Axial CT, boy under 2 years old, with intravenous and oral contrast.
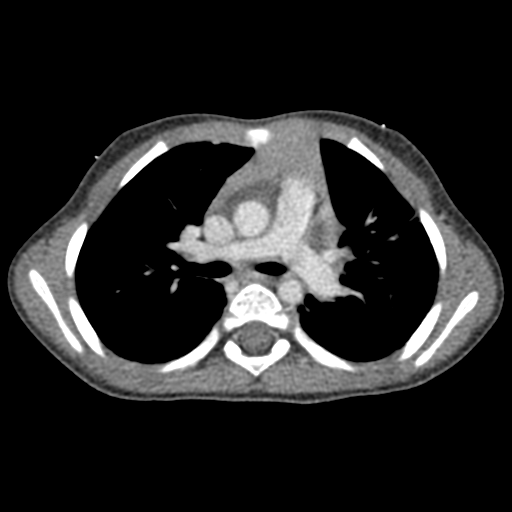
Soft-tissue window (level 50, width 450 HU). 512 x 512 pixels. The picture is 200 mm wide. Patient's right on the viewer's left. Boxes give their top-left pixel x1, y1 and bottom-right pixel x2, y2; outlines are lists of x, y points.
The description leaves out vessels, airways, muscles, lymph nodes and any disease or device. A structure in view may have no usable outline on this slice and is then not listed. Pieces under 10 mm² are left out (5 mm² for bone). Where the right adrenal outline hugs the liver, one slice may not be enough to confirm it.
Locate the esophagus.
At x1=238 y1=269 x2=268 y2=285.
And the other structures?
Right lung: outline [196, 142, 232, 144, 252, 150, 249, 158, 225, 178, 201, 221, 185, 224, 177, 238, 165, 245, 186, 262, 227, 264, 229, 272, 213, 279, 223, 289, 225, 304, 208, 332, 186, 353, 157, 362, 129, 359, 108, 347, 88, 319, 76, 289, 78, 257, 92, 226, 140, 171, 171, 149]
Thymus: outline [296, 135, 310, 136, 317, 141, 327, 193, 327, 198, 321, 205, 315, 179, 306, 171, 288, 168, 240, 186, 221, 205, 211, 211, 206, 211, 226, 179, 245, 165, 257, 150, 275, 140]; x1=322 y1=217 x2=342 y2=246
Spinal canal: x1=237 y1=322 x2=272 y2=353
Left lung: outline [323, 140, 337, 142, 362, 156, 385, 176, 422, 226, 437, 263, 435, 293, 429, 308, 399, 347, 377, 359, 357, 361, 338, 355, 316, 341, 300, 321, 299, 309, 308, 295, 322, 303, 332, 303, 350, 295, 362, 297, 341, 280, 347, 273, 346, 266, 358, 257, 351, 246, 338, 244, 346, 227, 332, 204, 320, 149]
Bones: outline [31, 270, 35, 270, 46, 283, 62, 320, 78, 341, 81, 346, 81, 351, 75, 349, 67, 340, 54, 314, 34, 288, 29, 275]; x1=65 y1=224 x2=86 y2=275; outline [71, 298, 77, 303, 94, 331, 102, 355, 93, 350, 80, 333, 69, 308, 69, 301]; outline [158, 142, 163, 142, 167, 148, 150, 160, 130, 179, 121, 185, 121, 181, 130, 168]; outline [214, 330, 216, 330, 217, 332, 217, 339, 210, 349, 202, 357, 194, 363, 182, 368, 176, 368, 168, 371, 162, 370, 168, 364, 184, 357, 197, 348, 209, 337]; x1=224 y1=284 x2=288 y2=329; outline [280, 339, 286, 340, 289, 344, 289, 347, 286, 352, 256, 375, 229, 358, 224, 350, 224, 347, 227, 342, 231, 341, 239, 348, 242, 355, 246, 357, 261, 357, 268, 355, 276, 342]; x1=248 y1=129 x2=269 y2=145; outline [297, 327, 308, 340, 319, 346, 326, 352, 343, 361, 352, 369, 332, 367, 318, 361, 297, 339, 295, 335, 295, 329]; outline [353, 140, 357, 141, 362, 146, 367, 148, 379, 160, 383, 167, 379, 167, 356, 149, 351, 147, 350, 144]; outline [437, 304, 440, 304, 441, 307, 431, 331, 422, 344, 410, 356, 402, 359, 401, 356, 408, 341, 428, 313]; outline [471, 292, 477, 293, 477, 300, 474, 306, 453, 326, 431, 356, 422, 364, 416, 365, 416, 360, 439, 337, 462, 300]; x1=420 y1=210 x2=446 y2=270
Skin surface: outline [303, 110, 352, 114, 404, 136, 429, 162, 455, 204, 488, 245, 501, 273, 503, 302, 492, 326, 458, 362, 436, 377, 408, 389, 321, 403, 131, 400, 109, 395, 87, 384, 27, 328, 8, 292, 10, 265, 26, 240, 62, 206, 96, 158, 118, 136, 142, 124, 177, 115, 254, 118]